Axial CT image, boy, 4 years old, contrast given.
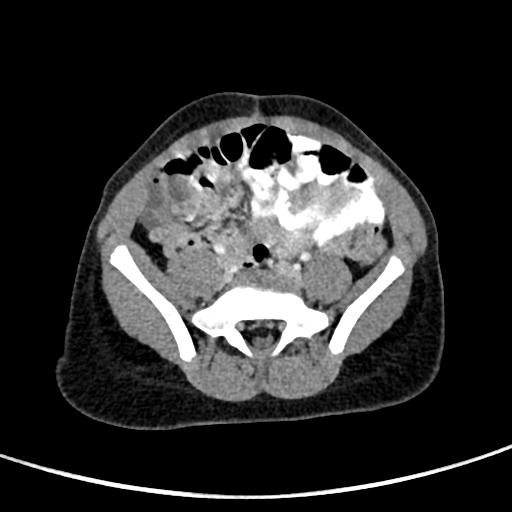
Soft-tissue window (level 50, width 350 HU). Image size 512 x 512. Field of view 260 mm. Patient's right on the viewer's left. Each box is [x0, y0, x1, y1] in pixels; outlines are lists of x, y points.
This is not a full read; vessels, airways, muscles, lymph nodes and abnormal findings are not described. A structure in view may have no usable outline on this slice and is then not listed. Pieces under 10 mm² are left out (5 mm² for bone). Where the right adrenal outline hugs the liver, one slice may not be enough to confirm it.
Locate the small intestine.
Outline 252,122 275,124 350,154 373,178 384,210 384,224 372,221 357,224 349,238 346,256 309,247 290,258 253,268 244,268 233,261 220,244 204,249 187,247 188,225 173,210 156,168 200,143.
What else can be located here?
Large intestine: outline 153,176 156,176 160,180 171,209 187,228 185,243 181,250 172,258 168,258 164,255 163,247 160,243 150,240 148,237 149,230 141,222 147,183 149,178; [349, 223, 387, 267]
Bones: outline 122,245 126,247 141,274 179,314 189,334 195,352 189,361 184,360 180,356 174,335 161,312 143,292 111,263 111,255 118,246; outline 238,287 296,296 307,308 325,314 327,325 309,337 295,337 274,354 287,325 286,321 274,318 240,320 234,327 251,353 248,355 232,345 223,335 212,336 192,321 197,312 208,308 226,292; outline 392,256 395,256 401,262 403,271 368,304 351,328 343,349 335,354 333,353 329,347 329,344 344,312 376,281
Skin surface: outline 217,92 288,93 320,100 357,125 421,192 437,229 446,332 439,369 431,383 415,397 363,413 173,431 133,430 101,423 78,412 63,397 57,384 56,370 70,294 86,232 106,182 172,113 192,100